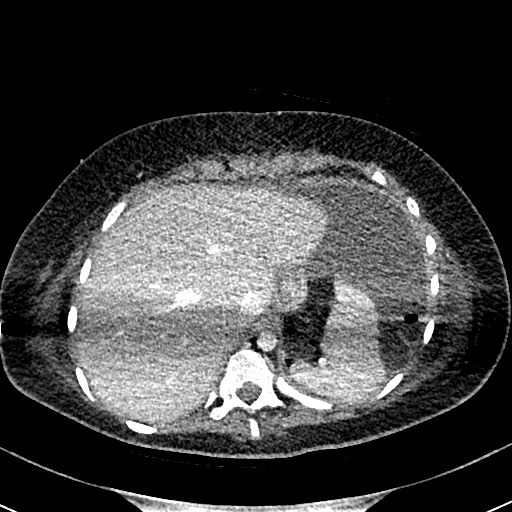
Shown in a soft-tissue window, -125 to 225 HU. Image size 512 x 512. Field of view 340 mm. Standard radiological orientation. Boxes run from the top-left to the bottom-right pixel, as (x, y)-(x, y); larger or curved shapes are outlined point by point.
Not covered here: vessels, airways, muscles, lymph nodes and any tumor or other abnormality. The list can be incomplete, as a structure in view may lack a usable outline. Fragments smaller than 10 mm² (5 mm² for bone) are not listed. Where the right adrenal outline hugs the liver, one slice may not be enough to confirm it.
CT, axial slice, male, 13 years old, with contrast.
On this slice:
Vertebral canal at (239, 385)-(256, 400). Esophagus at (276, 266)-(306, 311). Liver at outline (192, 183) (250, 186) (304, 196) (324, 207) (325, 227) (319, 243) (307, 259) (281, 266) (275, 271) (271, 294) (264, 289) (250, 288) (241, 296) (240, 311) (248, 318) (256, 317) (223, 360) (204, 401) (191, 413) (174, 421) (139, 421) (112, 409) (91, 389) (77, 347) (80, 303) (96, 253) (119, 217) (155, 192). Spleen: outline (337, 280) (365, 293) (373, 301) (377, 312) (377, 347) (385, 369) (385, 381) (375, 394) (358, 401) (320, 394) (289, 374) (290, 366) (296, 360) (319, 367) (328, 363) (320, 346) (325, 323) (334, 304) (334, 283). Bone: (68, 306)-(77, 330); outline (76, 368) (79, 368) (82, 371) (88, 384) (87, 386) (89, 392) (93, 398) (92, 400) (88, 397) (79, 384) (76, 375); (80, 259)-(91, 283); outline (121, 203) (123, 203) (124, 205) (119, 215) (104, 230) (102, 228) (108, 215) (115, 207); outline (128, 420) (150, 427) (154, 427) (156, 430) (151, 433) (137, 432) (128, 426) (126, 423); (206, 392)-(215, 406); outline (242, 350) (255, 352) (263, 359) (268, 370) (273, 375) (271, 387) (281, 404) (275, 406) (264, 405) (253, 411) (243, 406) (234, 406) (223, 416) (216, 419) (210, 415) (214, 409) (223, 405) (224, 399) (220, 395) (221, 382) (226, 374) (231, 357) with a hole (247, 380) (256, 383) (262, 389) (258, 398) (250, 406) (235, 394) (236, 388) (240, 387); (250, 420)-(258, 436); outline (279, 377) (283, 378) (285, 382) (300, 393) (324, 401) (330, 404) (331, 406) (327, 409) (319, 409) (304, 405) (296, 398) (283, 392) (278, 387) (276, 382); (372, 172)-(384, 183); (378, 374)-(402, 397); (406, 198)-(418, 215); (424, 320)-(433, 342); (425, 236)-(435, 253); (430, 274)-(438, 294). Body surface (skin): outline (277, 110) (339, 112) (382, 124) (422, 148) (466, 194) (489, 229) (510, 280) (510, 336) (482, 386) (456, 408) (386, 437) (352, 447) (327, 448) (265, 461) (203, 457) (128, 445) (92, 431) (20, 392) (1, 369) (1, 273) (23, 231) (59, 184) (101, 145) (142, 124) (202, 112).